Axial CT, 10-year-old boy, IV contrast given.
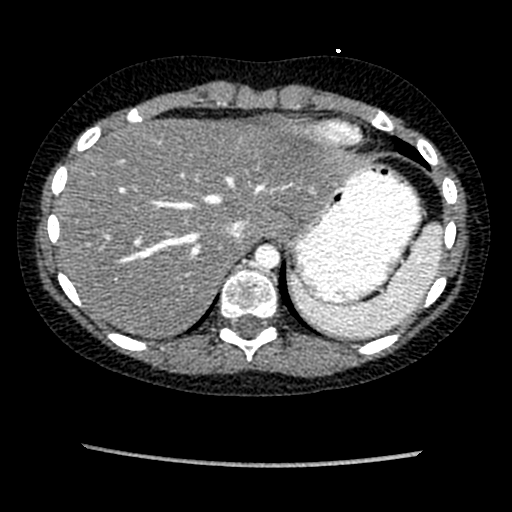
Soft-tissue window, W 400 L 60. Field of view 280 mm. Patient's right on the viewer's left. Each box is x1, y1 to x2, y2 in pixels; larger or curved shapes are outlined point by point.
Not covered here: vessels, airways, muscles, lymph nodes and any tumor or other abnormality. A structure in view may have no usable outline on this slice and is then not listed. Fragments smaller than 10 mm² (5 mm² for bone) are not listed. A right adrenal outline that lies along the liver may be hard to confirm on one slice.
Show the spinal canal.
Outline [242, 317, 252, 317, 258, 320, 261, 323, 260, 330, 251, 336, 245, 336, 238, 333, 234, 329, 233, 323].
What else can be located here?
Liver: outline [163, 120, 242, 124, 267, 132, 294, 148, 339, 151, 361, 161, 337, 182, 307, 221, 283, 232, 263, 233, 254, 238, 233, 261, 214, 298, 190, 326, 170, 336, 154, 337, 131, 333, 107, 322, 76, 290, 66, 274, 60, 254, 58, 207, 70, 172, 94, 144, 122, 128]
Left lung: x1=280 y1=279 x2=288 y2=302; x1=395 y1=139 x2=423 y2=162
Stomach: outline [371, 163, 389, 166, 409, 182, 419, 199, 421, 220, 394, 269, 378, 288, 355, 301, 329, 303, 312, 295, 304, 285, 292, 258, 289, 235, 309, 224, 349, 175]
Spleen: outline [431, 222, 438, 223, 442, 229, 437, 268, 421, 299, 393, 328, 369, 338, 339, 338, 319, 330, 302, 314, 292, 290, 293, 272, 306, 292, 322, 304, 350, 306, 368, 301, 386, 289, 423, 228]
Heart: outline [321, 117, 339, 117, 356, 123, 364, 133, 363, 142, 359, 145, 348, 147, 321, 147, 310, 143, 298, 132, 298, 126, 311, 118]
Skeleton: x1=47 y1=215 x2=59 y2=242; x1=51 y1=167 x2=67 y2=194; x1=58 y1=274 x2=80 y2=305; outline [95, 127, 99, 128, 100, 132, 97, 140, 88, 148, 79, 150, 77, 148, 77, 143, 80, 138, 85, 132]; outline [113, 333, 141, 342, 145, 345, 145, 347, 141, 350, 130, 350, 123, 348, 110, 339, 109, 335]; x1=127 y1=109 x2=141 y2=121; outline [270, 327, 274, 328, 276, 333, 275, 338, 261, 344, 253, 352, 251, 355, 251, 359, 249, 360, 247, 359, 246, 353, 242, 348, 235, 343, 225, 341, 220, 336, 221, 331, 224, 328, 227, 328, 234, 332, 239, 338, 250, 341, 254, 340, 261, 332]; outline [243, 270, 257, 272, 273, 287, 275, 293, 275, 310, 271, 315, 261, 317, 246, 312, 234, 317, 229, 317, 222, 313, 222, 286, 231, 277]; outline [389, 335, 395, 335, 397, 337, 387, 347, 371, 354, 360, 352, 360, 349, 368, 343]; x1=372 y1=111 x2=392 y2=130; x1=417 y1=139 x2=437 y2=164; x1=425 y1=277 x2=445 y2=305; x1=442 y1=178 x2=456 y2=203; x1=444 y1=222 x2=455 y2=247
Outer skin contour: outline [177, 55, 242, 60, 344, 56, 386, 68, 427, 96, 469, 150, 483, 183, 489, 212, 489, 249, 482, 281, 471, 308, 458, 326, 423, 357, 391, 374, 351, 387, 291, 396, 216, 396, 169, 389, 110, 371, 64, 344, 30, 300, 18, 262, 16, 223, 28, 169, 46, 134, 88, 89, 126, 66]